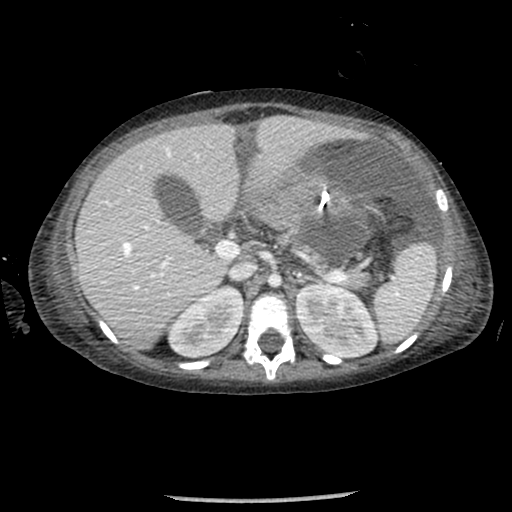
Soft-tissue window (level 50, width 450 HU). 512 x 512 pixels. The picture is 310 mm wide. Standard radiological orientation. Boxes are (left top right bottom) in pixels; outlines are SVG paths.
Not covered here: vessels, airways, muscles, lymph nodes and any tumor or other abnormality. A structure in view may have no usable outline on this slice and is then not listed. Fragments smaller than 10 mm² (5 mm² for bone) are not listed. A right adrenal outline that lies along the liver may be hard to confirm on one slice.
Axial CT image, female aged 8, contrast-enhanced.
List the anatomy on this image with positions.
Liver: outline M216 125L235 128L232 148L237 177L233 203L227 215L220 221L208 217L195 188L177 173L157 175L152 191L159 210L173 227L205 253L228 263L217 284L180 307L168 319L152 345L142 349L132 347L113 331L81 287L75 233L82 208L100 174L128 149L165 133Z; outline M273 117H289L337 126L363 137L341 138L320 144L301 159L282 184L250 194L246 192L245 184L255 159L258 128L266 119Z
Gallbladder: outline M164 174L179 176L191 186L204 218L221 228V233L217 240L207 242L191 236L167 218L154 194L156 180Z
Right kidney: outline M222 286L235 288L242 298V316L235 334L225 346L209 355L187 357L179 354L168 341L170 326L188 306Z
Stomach: outline M303 176H315L334 183L349 202L351 211L302 223L288 231L271 229L249 215L246 208L248 201L279 190L292 180Z
Spinal canal: (258 330 282 352)
Left kidney: outline M316 284L344 288L361 300L377 332V341L369 352L353 357H340L323 350L307 336L298 320L296 297L303 287Z
Pancreas: outline M299 245L307 246L317 252L324 259L327 264V267L324 268L312 256L299 249L297 247Z; (340 272 369 288)
Left adrenal gland: (300 275 322 281)
Spleen: outline M421 242L430 244L435 250L436 275L432 293L412 329L399 340L385 344L376 318L374 296L382 285L392 281L394 265L399 254L408 246Z
Bones: (100 321 117 342); (180 361 208 369); outline M265 296H274L285 306L287 315L286 324L294 352L293 361L287 360L282 362L275 371V376L272 379L266 376L265 368L259 362L249 363L244 356L247 349L246 344L252 306L257 300Z with a hole M270 326L277 329L286 338L281 352L271 361L260 354L261 351L257 345L259 335Z; (323 354 341 364); (396 334 416 352); (436 190 447 210); (442 267 451 291)
Skin surface: outline M247 88L305 90L363 104L401 124L434 155L467 206L491 265V310L485 326L472 341L447 355L363 385L312 393L231 395L176 391L134 381L97 366L69 348L33 315L22 327L11 321L2 292L7 288L21 290L25 286L30 251L42 222L68 179L107 135L130 118L158 104L197 92Z